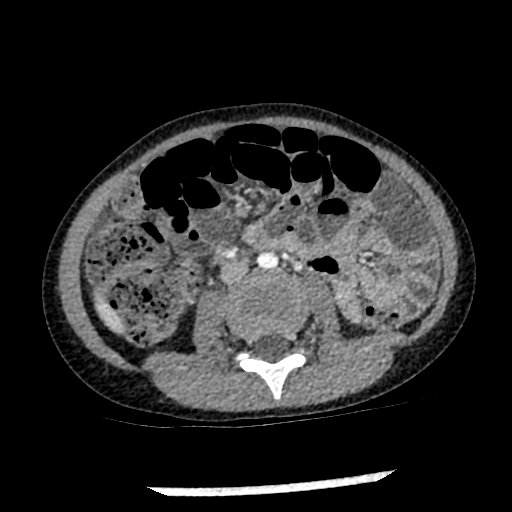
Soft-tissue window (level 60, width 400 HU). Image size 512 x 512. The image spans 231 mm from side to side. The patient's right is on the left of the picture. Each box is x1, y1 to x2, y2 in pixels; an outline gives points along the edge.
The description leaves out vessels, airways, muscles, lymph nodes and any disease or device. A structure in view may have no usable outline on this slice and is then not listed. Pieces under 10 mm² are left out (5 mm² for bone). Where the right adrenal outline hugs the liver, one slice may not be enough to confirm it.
Pediatric CT, axial slice, 4-year-old male, with intravenous contrast.
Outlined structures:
- Large bowel: outline [130, 174, 137, 177, 143, 211, 156, 224, 170, 253, 177, 258, 197, 260, 205, 271, 199, 293, 180, 328, 162, 344, 146, 350, 133, 347, 126, 341, 122, 318, 88, 283, 84, 270, 87, 239, 114, 190]; x1=322 y1=157 x2=333 y2=195; outline [365, 302, 377, 304, 386, 309, 391, 307, 397, 308, 402, 314, 402, 323, 395, 329, 371, 330, 365, 328, 362, 324, 361, 311, 362, 304]
- Liver: outline [94, 290, 100, 295, 119, 317, 123, 324, 124, 332, 117, 333, 112, 331, 101, 320, 96, 311, 92, 299, 92, 292]
- Small bowel: outline [247, 122, 301, 126, 355, 140, 376, 153, 413, 191, 429, 216, 440, 249, 437, 290, 431, 304, 417, 321, 405, 323, 402, 310, 395, 304, 386, 307, 364, 300, 359, 305, 360, 322, 349, 322, 334, 299, 331, 283, 285, 250, 254, 250, 221, 244, 206, 257, 182, 256, 173, 251, 159, 225, 143, 207, 140, 170, 173, 144, 207, 135, 222, 126] with a hole [322, 154, 330, 159, 336, 184, 335, 189, 324, 197, 320, 193]
- Bone: outline [243, 353, 247, 354, 249, 358, 258, 359, 272, 364, 277, 363, 280, 360, 295, 353, 301, 354, 305, 360, 300, 366, 292, 368, 287, 373, 281, 387, 280, 396, 277, 399, 274, 397, 274, 394, 266, 381, 257, 372, 246, 371, 239, 364, 241, 361, 237, 358, 240, 354]
- Body surface (skin): outline [265, 103, 300, 104, 337, 114, 400, 147, 433, 175, 459, 211, 473, 249, 474, 290, 461, 327, 429, 365, 403, 384, 372, 400, 334, 411, 241, 421, 190, 421, 145, 413, 110, 401, 74, 373, 48, 329, 42, 301, 42, 278, 46, 255, 58, 225, 80, 192, 106, 165, 156, 128, 195, 112]